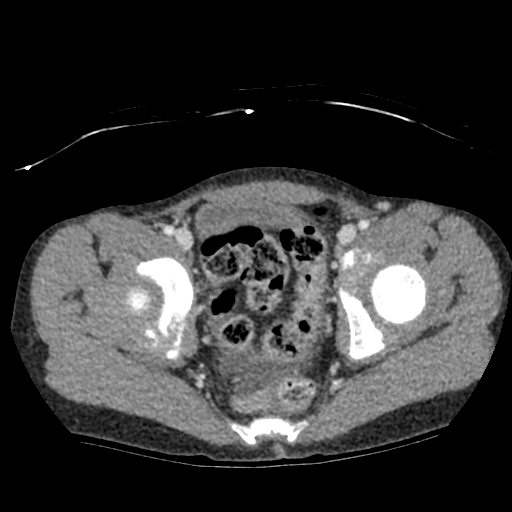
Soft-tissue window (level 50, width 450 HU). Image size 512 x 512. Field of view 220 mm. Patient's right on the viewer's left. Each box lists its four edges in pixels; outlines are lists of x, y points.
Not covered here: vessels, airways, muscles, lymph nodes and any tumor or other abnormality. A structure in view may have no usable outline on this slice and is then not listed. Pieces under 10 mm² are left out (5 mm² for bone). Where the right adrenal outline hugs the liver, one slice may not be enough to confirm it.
Axial CT, boy aged 7, contrast-enhanced.
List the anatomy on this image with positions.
| Organ or tissue | Where |
|---|---|
| Large intestine | outline (315, 204) (330, 207) (329, 218) (319, 225) (327, 244) (330, 287) (323, 335) (316, 355) (309, 361) (285, 363) (258, 359) (242, 350) (222, 348) (207, 320) (208, 297) (213, 283) (200, 264) (198, 237) (204, 232) (242, 223) (265, 231) (298, 228) with a hole (291, 260) (297, 277) (293, 314) (271, 321) (258, 336) (255, 322) (237, 309) (239, 299) (235, 289) (240, 283) (245, 285) (245, 306) (248, 310) (261, 314) (270, 312) (279, 302); 27.4 cm² |
| Urinary bladder | left=197, top=200, right=304, bottom=229; 4.4 cm² |
| Rectum | left=229, top=374, right=316, bottom=414; 4.5 cm² |
| Right femoral head | left=126, top=286, right=149, bottom=314; 1.0 cm² |
| Left femoral head | left=371, top=264, right=423, bottom=323; 4.5 cm² |
| Other bones | outline (164, 257) (175, 260) (184, 268) (193, 291) (190, 308) (181, 321) (184, 325) (181, 330) (179, 349) (174, 358) (169, 358) (166, 354) (169, 350) (175, 348) (174, 342) (177, 339) (180, 323) (176, 321) (174, 323) (175, 327) (172, 329) (168, 326) (166, 328) (168, 334) (166, 336) (161, 332) (158, 327) (158, 321) (164, 303) (162, 287) (149, 276) (142, 275) (136, 270) (141, 262); outline (266, 418) (277, 418) (285, 421) (291, 426) (295, 426) (295, 431) (298, 428) (297, 425) (299, 423) (306, 423) (300, 426) (301, 428) (299, 432) (292, 441) (289, 441) (287, 439) (288, 437) (285, 434) (279, 432) (274, 433) (272, 431) (268, 434) (263, 433) (256, 435) (254, 437) (255, 442) (252, 444) (244, 440) (232, 428) (232, 424) (248, 428) (255, 420); outline (340, 289) (361, 302) (362, 307) (367, 312) (374, 326) (381, 332) (381, 341) (384, 346) (379, 351) (358, 359) (353, 358) (349, 354) (350, 328) (347, 313) (340, 297); left=342, top=250, right=354, bottom=268 |
| Skin surface | outline (266, 166) (310, 170) (375, 194) (424, 200) (463, 210) (487, 224) (510, 248) (507, 299) (510, 303) (487, 363) (462, 405) (443, 425) (416, 437) (362, 451) (278, 461) (218, 461) (168, 455) (95, 439) (71, 429) (40, 392) (14, 336) (12, 316) (16, 287) (33, 243) (51, 226) (87, 212) (156, 200) (224, 172) |